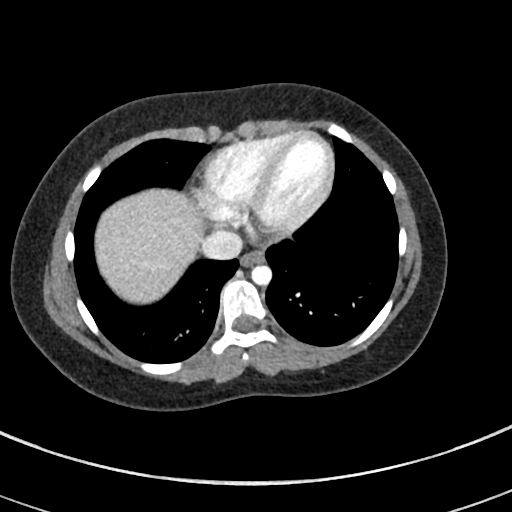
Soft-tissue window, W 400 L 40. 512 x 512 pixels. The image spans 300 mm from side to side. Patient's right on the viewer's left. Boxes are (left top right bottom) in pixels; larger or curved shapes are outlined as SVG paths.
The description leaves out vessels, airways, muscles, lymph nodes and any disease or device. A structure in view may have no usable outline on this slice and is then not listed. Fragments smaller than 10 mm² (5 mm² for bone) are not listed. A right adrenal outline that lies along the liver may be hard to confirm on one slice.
Axial CT image, female aged 6, contrast given.
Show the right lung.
Outline M154 140L203 144L207 150L181 186L146 185L120 195L99 212L93 226L91 248L93 263L103 285L126 306L150 308L161 302L197 262H237V268L219 290L217 313L204 343L187 357L167 363L133 357L104 334L80 294L74 268V229L86 193L111 164L141 144Z.
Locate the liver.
Outline M152 188L172 189L186 195L207 230L197 252L170 289L151 303L137 304L119 297L104 279L96 261L94 235L101 214L109 206L126 196Z.
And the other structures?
Spinal canal: (235 314 257 332)
Left lung: outline M336 139L350 144L374 166L391 195L397 218V268L385 302L358 333L334 345H317L295 337L270 310L266 291L273 272L266 252L285 240L296 243L295 234L330 197L336 176Z
Heart: outline M304 129L318 133L334 154L331 189L308 218L276 241L259 247L241 233L216 227L203 217L185 186L206 155L227 144Z
Esophagus: (239 250 264 267)
Bones: (65 232 73 259); (77 300 97 332); (83 168 99 190); (142 363 180 374); outline M240 281L249 283L255 289L264 314L259 318L246 313L242 308L239 315L235 317L231 323V330L242 334L265 330L271 334L275 340L264 339L249 346H240L234 343L229 344L220 353H215L212 347L222 338L226 330L223 311V292L228 284Z; (243 354 247 359); (329 125 351 141); outline M390 301L391 306L389 312L378 328L364 340L359 343L353 344L367 329L385 305Z; (383 171 396 193); (399 229 406 254)
Skin surface: outline M270 82L309 84L346 96L380 120L418 162L439 206L447 246L443 293L425 337L400 366L385 376L354 389L325 395H254L198 409L149 411L118 405L89 393L67 378L37 348L24 331L14 309L10 287L12 251L20 221L36 187L73 138L92 121L122 104L157 94Z